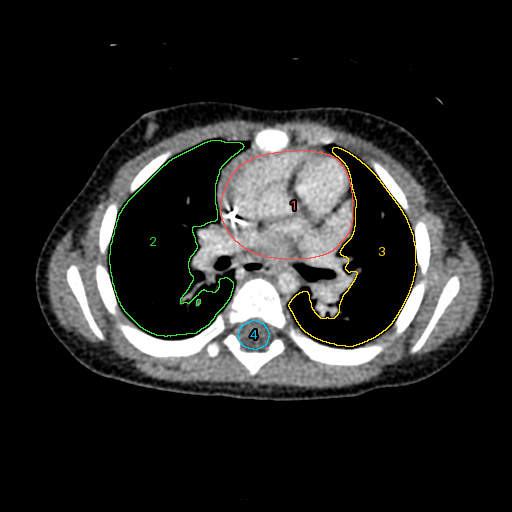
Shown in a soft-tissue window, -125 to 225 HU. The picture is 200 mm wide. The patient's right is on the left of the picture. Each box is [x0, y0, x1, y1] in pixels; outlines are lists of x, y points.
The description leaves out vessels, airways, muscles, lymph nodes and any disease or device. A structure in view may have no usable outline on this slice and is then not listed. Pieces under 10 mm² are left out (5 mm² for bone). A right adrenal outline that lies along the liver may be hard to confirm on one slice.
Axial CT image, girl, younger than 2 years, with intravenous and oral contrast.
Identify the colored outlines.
1: heart
2: right lung
3: left lung
4: spinal canal
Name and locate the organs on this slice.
Right lung: outline 210,140 240,142 244,146 219,170 215,184 217,219 192,228 197,248 189,259 188,267 193,280 180,302 188,303 203,289 214,292 220,278 229,278 233,288 224,306 208,325 196,333 156,335 140,327 124,311 116,296 109,264 114,228 127,201 163,165. Nipple region of the right breast: [143, 113, 157, 139]. The thymus is at outline 248,151 254,151 256,153 243,159 231,169 220,190 219,182 224,169 236,157. Heart: outline 296,150 329,154 345,169 353,200 349,232 332,251 310,258 274,258 249,251 234,240 222,221 220,201 224,188 232,173 247,160 263,154. Spinal canal: [238, 320, 269, 349]. The esophagus is at [242, 261, 273, 273]. Left lung: outline 333,147 349,152 376,175 405,215 415,245 413,281 398,314 381,333 353,346 336,345 311,336 300,327 288,306 296,294 307,291 314,311 321,318 333,318 357,273 345,269 348,259 339,252 354,230 356,200 348,169 332,152. Skeleton at outline 72,266 74,266 77,269 83,286 89,312 101,333 101,337 99,337 90,327 80,303 68,283 67,272; [96, 266, 115, 312]; [99, 205, 116, 251]; outline 219,316 223,322 223,329 206,342 198,351 185,356 154,356 146,353 136,347 126,337 121,327 128,326 159,340 181,341 199,335 209,328; outline 165,154 167,154 167,156 163,162 141,184 136,188 132,189 131,185 136,176 149,163; outline 230,335 236,338 239,343 239,349 242,352 265,353 275,340 281,341 283,349 278,354 262,364 254,373 251,373 224,342 226,338; [230, 279, 284, 327]; [256, 130, 287, 151]; outline 292,331 297,336 306,338 321,346 329,348 354,350 359,348 378,346 381,349 369,360 362,363 354,365 328,364 312,359 293,338 291,335; outline 376,164 387,172 401,190 405,197 407,207 404,207 388,189 376,171; [397, 283, 424, 332]; outline 453,277 457,278 459,284 456,294 437,319 423,344 418,349 413,350 414,346 428,326 438,305 440,296 444,288 450,279; [415, 222, 430, 272]. Outer skin contour: outline 199,101 264,108 351,108 386,118 412,134 433,158 473,219 491,263 493,292 489,309 480,328 461,353 441,370 414,383 349,397 295,401 161,391 105,377 76,360 51,331 38,301 36,269 44,242 102,155 129,125 154,110.